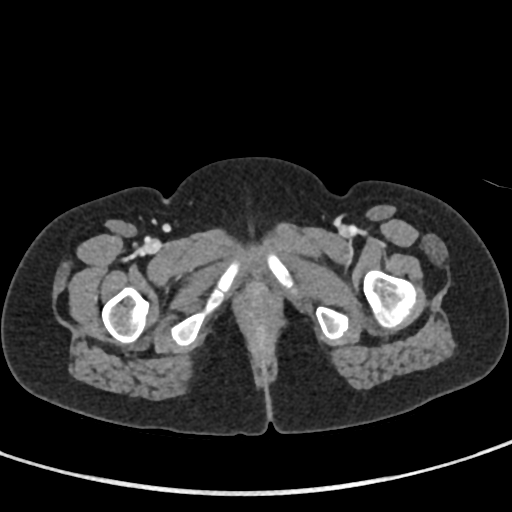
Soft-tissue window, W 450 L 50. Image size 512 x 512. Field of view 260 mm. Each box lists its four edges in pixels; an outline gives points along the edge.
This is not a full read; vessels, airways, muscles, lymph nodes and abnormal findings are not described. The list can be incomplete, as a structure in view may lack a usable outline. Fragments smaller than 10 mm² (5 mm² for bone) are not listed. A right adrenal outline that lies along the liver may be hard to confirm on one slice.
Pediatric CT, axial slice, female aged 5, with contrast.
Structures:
Right proximal femur: left=102, top=288, right=148, bottom=342; 4.7 cm²
Left proximal femur: left=363, top=271, right=415, bottom=327; 5.4 cm²
Other bones: outline (232, 264) (237, 265) (237, 271) (218, 304) (212, 309) (211, 313) (206, 319) (202, 321) (195, 338) (187, 345) (180, 345) (177, 343) (172, 336) (172, 328) (189, 317) (197, 314) (206, 307) (212, 297) (212, 294) (218, 282); outline (271, 255) (275, 256) (287, 270) (288, 277) (291, 281) (291, 285) (289, 287) (284, 285) (276, 277) (270, 268) (268, 258); left=316, top=307, right=347, bottom=338
Skin surface: outline (238, 157) (285, 160) (305, 168) (337, 190) (373, 180) (402, 184) (426, 192) (452, 207) (486, 246) (510, 297) (510, 341) (494, 367) (475, 383) (401, 415) (357, 427) (317, 433) (268, 432) (219, 437) (121, 429) (77, 417) (28, 392) (1, 358) (0, 314) (1, 299) (37, 235) (56, 217) (86, 202) (133, 187) (170, 190) (208, 164)